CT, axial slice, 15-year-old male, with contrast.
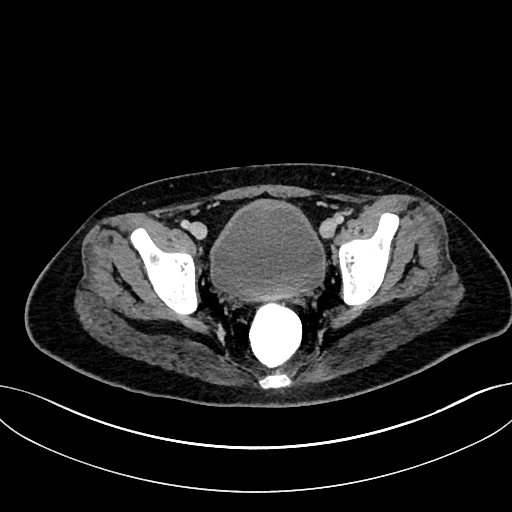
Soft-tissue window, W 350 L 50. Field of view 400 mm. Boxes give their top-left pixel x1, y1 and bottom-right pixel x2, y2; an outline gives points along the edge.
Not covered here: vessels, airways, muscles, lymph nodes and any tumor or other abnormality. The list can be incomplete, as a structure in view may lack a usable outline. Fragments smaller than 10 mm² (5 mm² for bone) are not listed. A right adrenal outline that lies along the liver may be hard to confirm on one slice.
On this slice:
Urinary bladder: outline [260, 199, 287, 202, 303, 213, 323, 249, 324, 277, 318, 286, 291, 297, 254, 301, 228, 294, 213, 284, 210, 267, 212, 247, 231, 217, 240, 208]; 56.6 cm². The rectum is at outline [268, 303, 291, 310, 301, 322, 301, 340, 297, 349, 275, 367, 264, 364, 255, 355, 249, 337, 250, 328, 257, 311]; 15.6 cm². Bones: outline [138, 228, 144, 229, 154, 244, 163, 252, 185, 253, 191, 257, 194, 265, 194, 286, 197, 302, 193, 311, 180, 314, 168, 306, 156, 293, 144, 261, 131, 239, 132, 233]; outline [276, 375, 286, 376, 289, 382, 285, 385, 281, 385, 278, 387, 264, 387, 260, 382, 269, 376]; outline [384, 213, 396, 215, 398, 225, 390, 242, 383, 279, 375, 292, 363, 303, 348, 304, 343, 298, 339, 250, 344, 244, 353, 240, 369, 239, 378, 228, 380, 218]. Skin surface at outline [291, 162, 349, 166, 392, 176, 419, 188, 450, 210, 473, 231, 510, 277, 510, 327, 386, 387, 330, 403, 274, 409, 212, 407, 136, 393, 83, 375, 51, 358, 32, 342, 24, 314, 35, 281, 69, 238, 107, 201, 142, 184, 171, 176, 234, 166].